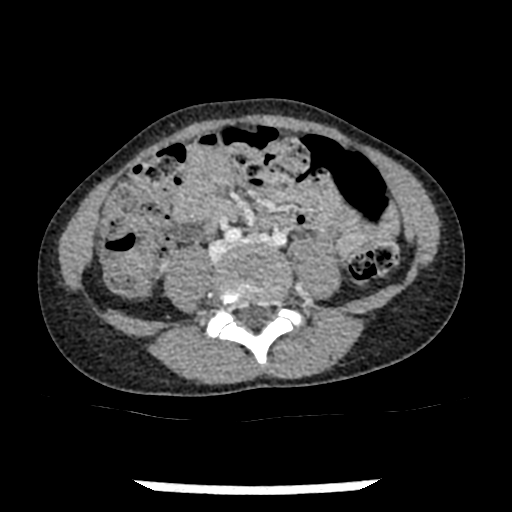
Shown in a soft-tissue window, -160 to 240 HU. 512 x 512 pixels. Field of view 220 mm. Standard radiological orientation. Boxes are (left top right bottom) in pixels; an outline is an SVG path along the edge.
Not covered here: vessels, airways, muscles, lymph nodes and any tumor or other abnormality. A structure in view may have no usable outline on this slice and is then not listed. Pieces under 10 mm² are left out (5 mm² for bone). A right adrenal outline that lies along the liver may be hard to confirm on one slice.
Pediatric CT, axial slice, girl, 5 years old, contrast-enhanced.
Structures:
| Structure | Location |
|---|---|
| Small intestine | outline M210 130L217 132L234 163L249 178L269 170L297 185L328 180L355 215L374 225L393 202L400 220L397 241L370 243L346 259H340L315 232L290 229L276 223L269 230L258 229L257 218L260 215L313 213L319 209L316 206L304 208L294 202L277 203L256 191L235 188L229 196L240 210L241 219L234 221L221 214L217 219L221 237L177 246L169 225L188 162L187 142Z |
| Large intestine | outline M174 142L183 143L187 154L167 225L172 246L155 292L143 301L129 299L112 291L102 278L96 245L100 212L107 196L129 168Z; outline M234 125L271 126L281 138L318 133L361 151L374 163L388 186L387 206L378 221L372 223L351 208L330 179L299 183L271 168L248 175L222 140V130Z; (347 243 399 287) |
| Skeleton | outline M282 309L291 310L297 313L300 316V321L297 324L293 323L292 328L289 331L280 334L268 346L264 363H260L254 353L244 344L222 339L218 335L212 337L207 332L210 320L218 312L223 311L232 317L237 326L243 328L253 336H258L269 323L279 316L278 313Z; (223 293 238 303) |
| Outer skin contour | outline M264 98L293 100L319 108L402 152L436 181L455 212L464 247L463 282L449 319L434 338L408 357L356 377L318 385L180 397L125 392L88 377L57 347L40 306L38 257L54 214L93 171L134 136L164 116L197 104Z |